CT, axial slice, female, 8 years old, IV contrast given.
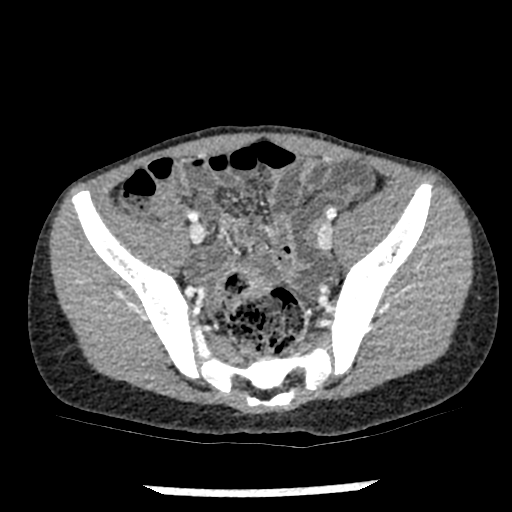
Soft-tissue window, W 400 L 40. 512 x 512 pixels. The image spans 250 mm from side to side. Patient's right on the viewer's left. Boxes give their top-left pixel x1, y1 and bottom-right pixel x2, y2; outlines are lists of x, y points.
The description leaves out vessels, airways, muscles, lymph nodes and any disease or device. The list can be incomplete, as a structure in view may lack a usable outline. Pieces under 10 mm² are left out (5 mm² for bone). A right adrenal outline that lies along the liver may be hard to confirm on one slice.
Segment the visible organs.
[{"structure": "large intestine", "location": ["x1=117 y1=165 x2=156 y2=219", "outline [230, 264, 244, 264, 253, 266, 262, 272, 269, 281, 267, 283, 255, 285, 246, 289, 238, 295, 229, 306, 224, 309, 216, 310, 210, 305, 209, 298, 215, 288, 219, 274]"]},
{"structure": "small intestine", "location": ["outline [256, 140, 268, 140, 308, 156, 364, 160, 373, 170, 373, 189, 354, 205, 344, 209, 329, 207, 324, 211, 325, 219, 315, 232, 315, 240, 321, 250, 330, 252, 334, 257, 338, 276, 333, 284, 319, 286, 314, 304, 305, 305, 293, 289, 272, 281, 257, 266, 231, 262, 220, 268, 207, 296, 207, 303, 213, 311, 210, 317, 204, 306, 206, 287, 203, 283, 191, 284, 185, 280, 184, 263, 195, 248, 208, 246, 217, 240, 223, 242, 233, 255, 251, 254, 254, 251, 252, 245, 236, 245, 232, 236, 233, 222, 252, 214, 263, 226, 273, 220, 266, 190, 274, 184, 275, 174, 259, 165, 257, 179, 239, 187, 217, 188, 214, 200, 224, 212, 208, 230, 202, 225, 195, 208, 197, 190, 189, 196, 180, 197, 180, 202, 188, 207, 184, 220, 168, 221, 152, 213, 158, 180, 146, 162, 162, 156, 208, 156]"]},
{"structure": "rectum", "location": ["outline [272, 283, 286, 287, 300, 299, 306, 315, 306, 332, 302, 341, 291, 352, 271, 359, 252, 361, 242, 356, 230, 343, 225, 325, 226, 312, 248, 290]"]},
{"structure": "skeleton", "location": ["outline [86, 190, 100, 219, 119, 244, 136, 259, 167, 274, 175, 282, 187, 305, 198, 377, 190, 377, 177, 367, 153, 328, 135, 290, 97, 254, 86, 237, 72, 201, 77, 193]", "x1=195 y1=329 x2=209 y2=357", "outline [318, 348, 325, 350, 329, 356, 331, 370, 315, 389, 307, 388, 306, 369, 299, 365, 292, 368, 278, 385, 269, 388, 258, 387, 249, 378, 233, 373, 229, 377, 230, 390, 228, 392, 223, 392, 217, 388, 201, 372, 203, 363, 212, 359, 235, 368, 246, 369, 253, 363, 263, 359, 302, 357, 309, 355]", "x1=247 y1=391 x2=293 y2=406", "outline [424, 183, 431, 186, 431, 195, 422, 232, 385, 286, 369, 322, 370, 329, 363, 335, 351, 364, 344, 372, 336, 374, 332, 324, 346, 276, 389, 234, 416, 190]"]},
{"structure": "outer skin contour", "location": ["outline [215, 126, 290, 126, 315, 130, 427, 164, 456, 186, 483, 228, 495, 264, 499, 293, 497, 326, 491, 347, 477, 372, 459, 392, 435, 407, 403, 419, 346, 435, 324, 437, 297, 433, 208, 436, 157, 429, 76, 409, 51, 391, 32, 354, 27, 294, 34, 249, 57, 199, 73, 182, 94, 170, 176, 136]"]}]